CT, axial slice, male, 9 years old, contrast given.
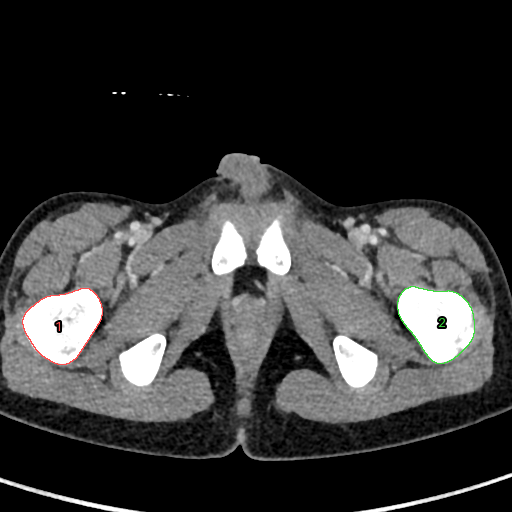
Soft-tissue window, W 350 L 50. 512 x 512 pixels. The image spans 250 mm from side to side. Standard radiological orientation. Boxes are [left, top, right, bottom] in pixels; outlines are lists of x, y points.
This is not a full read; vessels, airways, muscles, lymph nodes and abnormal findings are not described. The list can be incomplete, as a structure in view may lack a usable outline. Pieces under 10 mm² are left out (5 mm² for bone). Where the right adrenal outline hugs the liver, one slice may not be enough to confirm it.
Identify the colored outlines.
1: upper right femur
2: upper left femur
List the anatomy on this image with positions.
Rectum: [235, 326, 260, 354]
Prostate gland: [228, 297, 266, 324]
Upper right femur: outline 80,288 89,288 97,295 102,307 101,319 77,357 69,363 57,364 35,349 24,331 22,319 25,312 40,299
Upper left femur: outline 410,286 456,292 471,307 474,319 473,337 453,359 444,363 432,361 401,320 397,309 398,297
Remaining bones: [119, 334, 165, 385]; [212, 222, 246, 274]; [256, 220, 290, 274]; [333, 335, 377, 387]
Body surface (skin): outline 233,154 258,158 335,203 357,205 385,200 425,199 443,202 469,216 485,234 510,277 510,412 398,447 297,461 266,461 242,454 211,459 142,455 68,439 1,417 0,253 3,250 1,246 21,221 42,202 68,192 103,192 149,202 168,200 206,178 222,160